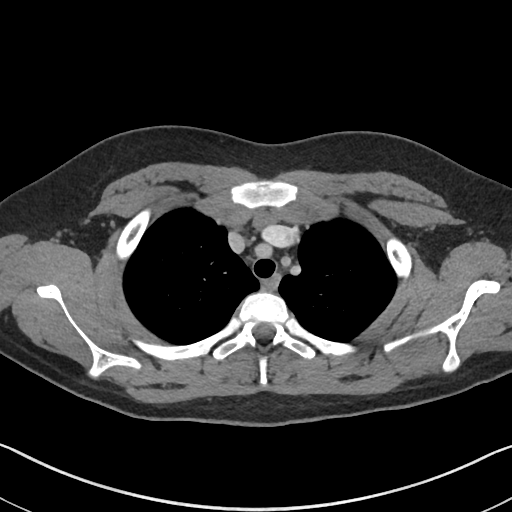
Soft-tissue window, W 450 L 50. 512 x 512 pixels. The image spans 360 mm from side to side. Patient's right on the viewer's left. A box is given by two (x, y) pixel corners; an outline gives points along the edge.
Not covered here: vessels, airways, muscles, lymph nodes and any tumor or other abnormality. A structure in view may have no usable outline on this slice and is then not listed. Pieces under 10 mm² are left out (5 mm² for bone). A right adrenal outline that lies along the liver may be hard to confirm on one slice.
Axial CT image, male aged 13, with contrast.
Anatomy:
The spinal canal is at outline (259, 323) (267, 323) (275, 328) (275, 333) (270, 339) (261, 340) (253, 335) (252, 330). The right lung is at outline (184, 208) (210, 218) (225, 229) (229, 249) (249, 269) (258, 287) (243, 297) (218, 331) (190, 343) (173, 343) (157, 335) (135, 315) (124, 292) (124, 273) (146, 231) (165, 214). Left lung: outline (334, 220) (351, 222) (370, 234) (395, 275) (395, 288) (387, 304) (346, 341) (327, 339) (309, 331) (278, 290) (285, 276) (298, 276) (302, 272) (298, 247) (306, 232) (315, 224). The thymus is at outline (262, 211) (270, 212) (276, 218) (277, 221) (275, 223) (268, 223) (260, 230) (257, 230) (252, 226) (252, 220) (255, 214). Esophagus: outline (276, 273) (280, 274) (280, 278) (276, 288) (272, 290) (265, 287) (262, 284) (261, 280) (269, 279). Bones at outline (51, 284) (54, 285) (60, 291) (63, 304) (74, 323) (96, 346) (112, 354) (133, 358) (140, 366) (136, 368) (130, 365) (115, 364) (107, 367) (97, 375) (92, 375) (90, 373) (90, 370) (94, 360) (92, 350) (89, 345) (69, 320) (61, 304) (54, 298) (41, 297) (37, 292) (37, 289) (40, 286); outline (144, 211) (148, 212) (148, 220) (145, 229) (133, 250) (125, 257) (121, 257) (117, 252) (118, 240) (126, 226) (136, 216); outline (234, 318) (239, 321) (238, 326) (229, 334) (217, 340) (210, 346) (205, 353) (197, 356) (176, 359) (165, 359) (145, 351) (137, 343) (142, 342) (145, 344) (164, 347) (188, 346) (221, 332) (229, 325); outline (259, 293) (271, 294) (283, 301) (288, 316) (286, 321) (293, 319) (307, 333) (323, 340) (347, 345) (351, 348) (351, 351) (342, 354) (325, 353) (305, 337) (291, 332) (284, 321) (279, 322) (291, 338) (309, 347) (314, 352) (313, 357) (304, 357) (286, 346) (282, 340) (274, 343) (276, 327) (271, 321) (260, 320) (251, 328) (251, 334) (255, 340) (253, 345) (247, 341) (241, 347) (220, 359) (214, 357) (213, 354) (217, 348) (242, 331) (245, 324) (240, 318) (242, 306) (249, 296); outline (261, 182) (282, 182) (294, 186) (297, 189) (295, 198) (280, 206) (263, 204) (254, 207) (248, 207) (233, 200) (232, 189) (234, 187) (241, 186) (246, 183); (260, 359)-(266, 384); outline (478, 280) (497, 282) (499, 284) (499, 289) (495, 293) (482, 293) (474, 300) (465, 321) (455, 337) (454, 346) (459, 362) (454, 368) (446, 370) (443, 367) (450, 351) (450, 339) (448, 335) (441, 330) (431, 332) (413, 340) (408, 339) (388, 351) (384, 348) (387, 344) (401, 340) (414, 332) (430, 330) (456, 314) (463, 305) (468, 288); outline (390, 240) (396, 240) (402, 244) (409, 255) (411, 266) (409, 269) (409, 273) (406, 276) (399, 275) (390, 261) (387, 253) (387, 244). Skin surface at outline (160, 125) (204, 128) (270, 144) (343, 131) (382, 132) (422, 144) (478, 174) (510, 186) (511, 373) (412, 407) (271, 427) (246, 427) (132, 417) (79, 397) (1, 355) (0, 201) (110, 136).